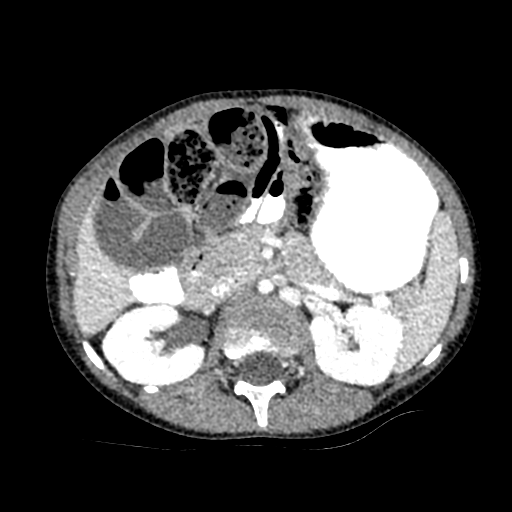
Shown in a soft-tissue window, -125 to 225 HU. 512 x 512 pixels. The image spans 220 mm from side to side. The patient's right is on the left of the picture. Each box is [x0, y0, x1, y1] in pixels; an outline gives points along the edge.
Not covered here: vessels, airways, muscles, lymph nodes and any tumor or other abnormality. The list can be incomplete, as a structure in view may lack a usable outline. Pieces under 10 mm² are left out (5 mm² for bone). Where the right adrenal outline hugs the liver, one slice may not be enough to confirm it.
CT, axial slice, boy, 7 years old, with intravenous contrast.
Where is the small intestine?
At [126, 267, 183, 305]; outline 255,104 260,104 266,114 280,124 283,129 282,151 287,225 285,231 280,235 265,223 258,221 240,223 250,202 256,174 266,159 269,148 266,128 254,106.
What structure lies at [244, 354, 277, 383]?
Spinal canal.
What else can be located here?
Liver: outline 95,194 91,224 95,244 123,276 132,301 103,328 85,338 78,330 74,306 74,290 79,267 76,243 84,215
Large intestine: outline 230,107 250,107 261,122 267,144 239,221 210,241 188,246 172,267 125,274 103,253 95,236 95,209 106,177 138,144; outline 266,104 283,106 288,109 295,134 305,149 309,160 321,176 321,187 313,213 304,229 298,229 290,220 290,209 286,194 285,128 268,113 265,107
Right kidney: outline 154,304 170,306 180,318 155,339 154,350 158,355 168,354 188,343 198,344 204,350 199,367 181,381 167,384 129,381 115,370 102,351 104,334 121,315 133,308
Pancreas: outline 247,223 258,223 264,227 260,236 260,254 263,261 240,262 221,272 210,284 192,290 184,290 180,281 180,263 184,252 194,245 209,244 227,231; outline 290,230 295,230 306,236 317,260 339,287 334,287 324,283 299,281 288,274 283,264 282,250 284,236; [390, 286, 420, 317]
Duodenum: outline 249,263 256,263 263,266 276,266 277,269 269,275 247,282 232,294 201,309 187,310 184,308 183,300 188,293 205,289 228,270
Stomach: outline 299,111 328,116 381,134 407,153 435,187 439,204 427,236 421,266 399,289 381,295 351,291 329,273 314,251 310,226 324,177 294,126 293,117
Left kidney: outline 356,304 382,308 392,313 402,327 401,347 393,368 383,382 373,386 352,385 329,377 318,367 314,354 310,327 312,319 325,312 346,311
Spleen: outline 440,211 449,215 457,243 458,270 453,302 445,326 435,343 423,356 397,375 394,370 404,344 405,318 423,292 432,233
Bones: [84, 342, 103, 368]; [146, 387, 155, 391]; outline 257,332 257,335 259,337 262,337 269,341 269,344 267,346 268,348 274,347 276,350 266,348 255,349 253,351 243,354 238,358 231,358 226,354 225,348 227,348 230,345 237,346 239,343 241,345 245,345 250,340 250,338; outline 276,380 283,385 285,390 282,393 276,392 270,397 267,403 267,423 264,426 261,426 258,424 254,407 250,400 244,394 237,394 234,391 234,387 239,381 244,381 254,386 266,386; [423, 344, 440, 364]; [459, 258, 467, 282]
Skin surface: outline 273,89 310,90 360,106 405,132 445,168 466,200 477,233 481,281 476,314 460,349 425,387 397,408 355,429 309,440 205,440 179,435 154,426 107,399 82,375 64,350 52,323 46,291 46,258 52,219 62,193 80,169 107,144 147,116 199,94